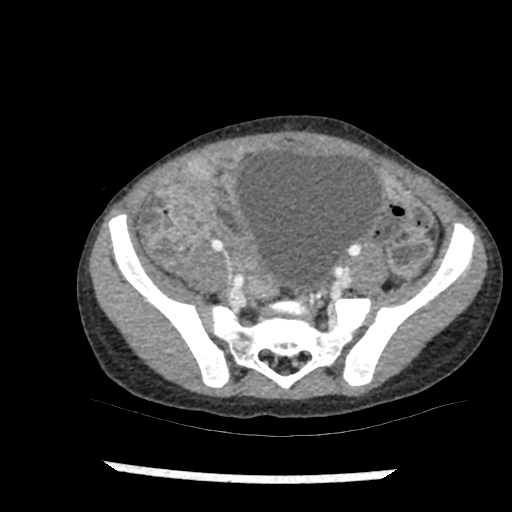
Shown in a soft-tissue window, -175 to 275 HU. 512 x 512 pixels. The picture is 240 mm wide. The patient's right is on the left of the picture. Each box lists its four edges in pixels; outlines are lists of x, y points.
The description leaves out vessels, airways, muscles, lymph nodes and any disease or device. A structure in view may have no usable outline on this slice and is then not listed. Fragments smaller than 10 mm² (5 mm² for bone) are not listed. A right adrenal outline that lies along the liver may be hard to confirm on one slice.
Axial CT, male aged 6, IV contrast given.
Anatomy:
- Small bowel: outline (212, 150) (241, 154) (229, 170) (228, 190) (235, 215) (258, 267) (246, 274) (236, 271) (224, 242) (212, 236) (192, 253) (181, 271) (165, 270) (149, 257) (142, 246) (139, 231) (141, 210) (153, 188) (170, 170) (194, 155)
- Large bowel: left=244, top=269, right=280, bottom=302; outline (377, 163) (406, 185) (433, 213) (438, 222) (437, 246) (431, 261) (420, 273) (406, 280) (390, 271) (385, 259) (385, 247) (372, 238) (387, 203) (386, 184) (376, 166)
- Bladder: outline (274, 144) (312, 152) (348, 151) (359, 154) (377, 169) (385, 187) (384, 208) (374, 230) (347, 249) (322, 286) (307, 292) (287, 291) (261, 267) (232, 199) (229, 178) (235, 163) (251, 150)
- Bone: outline (121, 214) (126, 216) (132, 247) (146, 275) (168, 298) (194, 306) (208, 337) (223, 353) (228, 379) (222, 386) (212, 387) (203, 381) (198, 363) (181, 334) (170, 320) (126, 279) (119, 268) (108, 223); outline (336, 298) (367, 298) (370, 301) (369, 311) (330, 364) (314, 368) (287, 388) (252, 367) (239, 364) (230, 344) (214, 333) (212, 309) (215, 306) (233, 312) (242, 327) (250, 328) (264, 320) (282, 318) (301, 320) (318, 332) (328, 333) (332, 329) (330, 321) (337, 317) (334, 305) with a hole (265, 347) (282, 355) (306, 349) (312, 359) (298, 372) (281, 376) (258, 359) (257, 353); left=272, top=301, right=304, bottom=314; outline (457, 223) (467, 228) (474, 237) (469, 263) (447, 287) (410, 314) (396, 328) (378, 358) (371, 379) (362, 385) (350, 385) (343, 376) (347, 355) (375, 321) (382, 307) (404, 304) (428, 284) (441, 265) (451, 241) (454, 225)
- Body surface (skin): outline (280, 115) (323, 116) (349, 123) (431, 173) (476, 213) (495, 243) (502, 268) (499, 303) (487, 333) (456, 370) (431, 387) (403, 399) (336, 416) (228, 418) (160, 405) (128, 392) (98, 364) (80, 318) (76, 276) (92, 225) (107, 203) (128, 182) (182, 144) (218, 128)